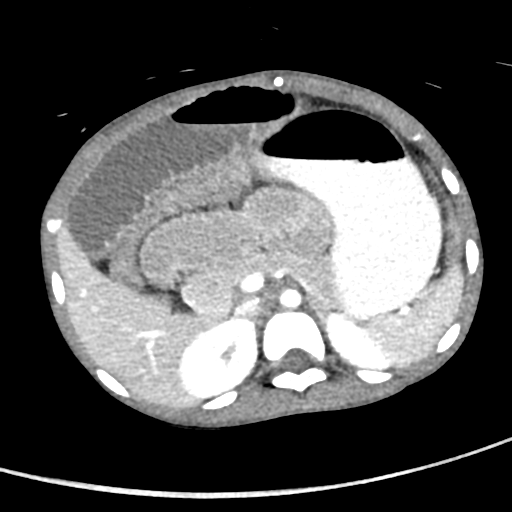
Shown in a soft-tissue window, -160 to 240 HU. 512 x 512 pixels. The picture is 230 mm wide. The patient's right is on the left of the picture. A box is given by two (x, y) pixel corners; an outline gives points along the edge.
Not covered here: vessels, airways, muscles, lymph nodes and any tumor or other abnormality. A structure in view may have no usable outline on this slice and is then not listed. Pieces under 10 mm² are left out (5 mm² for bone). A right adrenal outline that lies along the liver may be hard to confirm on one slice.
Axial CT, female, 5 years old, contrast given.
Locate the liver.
Outline (61, 227) (84, 260) (104, 277) (174, 312) (195, 314) (216, 322) (185, 345) (177, 365) (180, 389) (199, 402) (176, 406) (146, 398) (119, 382) (92, 357) (70, 315) (58, 258).
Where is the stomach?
Outline (326, 108) (354, 110) (387, 126) (421, 173) (441, 221) (439, 252) (422, 289) (397, 307) (365, 319) (346, 315) (338, 307) (332, 274) (336, 227) (328, 209) (315, 196) (290, 182) (263, 177) (251, 163) (258, 144) (276, 127) (300, 114).
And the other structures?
Small intestine: outline (231, 84) (280, 87) (298, 95) (305, 105) (247, 149) (160, 189) (105, 256) (91, 260) (83, 255) (68, 232) (65, 212) (73, 188) (95, 159) (118, 136) (138, 123); outline (274, 187) (303, 192) (325, 208) (332, 223) (332, 237) (323, 254) (306, 257) (294, 251) (258, 247) (225, 267) (184, 269) (170, 286) (156, 285) (145, 276) (140, 264) (140, 247) (154, 229) (185, 214) (235, 210) (249, 195)
Large intestine: outline (237, 157) (244, 157) (249, 164) (252, 184) (248, 190) (229, 201) (177, 211) (152, 224) (140, 237) (134, 253) (135, 263) (143, 280) (143, 287) (139, 291) (110, 277) (109, 263) (114, 248) (159, 194) (189, 176); outline (422, 162) (427, 162) (430, 164) (441, 182) (453, 209) (459, 230) (460, 257) (458, 260) (455, 259) (447, 265) (445, 264) (445, 211) (433, 184) (421, 166)
Right kidney: outline (233, 319) (249, 320) (255, 327) (257, 355) (253, 366) (237, 385) (213, 396) (198, 397) (186, 392) (179, 380) (179, 364) (183, 352) (202, 333)
Duodenum: (181, 269)-(232, 318)
Pancreas: outline (285, 253) (291, 253) (307, 260) (322, 259) (327, 261) (330, 268) (335, 307) (314, 307) (308, 298) (310, 290) (308, 284) (287, 269) (253, 271) (238, 283) (234, 283) (232, 274) (234, 266) (258, 255); outline (435, 280) (438, 280) (438, 282) (425, 301) (419, 308) (411, 312) (410, 311) (419, 295)
Spinal canal: (284, 348)-(309, 372)
Left adrenal gland: (316, 311)-(326, 324)
Left kidney: outline (332, 314) (344, 316) (368, 332) (389, 354) (391, 358) (390, 365) (379, 369) (370, 369) (356, 365) (341, 356) (334, 347) (327, 330) (327, 320)
Spleen: outline (454, 262) (460, 265) (463, 273) (463, 291) (451, 323) (420, 359) (411, 363) (395, 364) (387, 349) (368, 329) (368, 322) (380, 315) (408, 315) (417, 312)
Skeleton: (47, 219)-(61, 232); (52, 272)-(65, 303); (97, 369)-(128, 396); (203, 391)-(236, 409); (263, 311)-(324, 360); (272, 368)-(325, 391); (357, 369)-(390, 383); (437, 324)-(459, 351); (442, 168)-(459, 193); (466, 239)-(478, 273)
Outer skin contour: outline (275, 70) (310, 72) (367, 88) (400, 106) (437, 140) (466, 186) (481, 238) (483, 275) (475, 314) (463, 341) (443, 365) (417, 383) (379, 401) (229, 429) (169, 425) (111, 395) (85, 369) (66, 343) (52, 313) (43, 276) (40, 227) (44, 207) (81, 145) (121, 114) (164, 94) (191, 87) (230, 84)